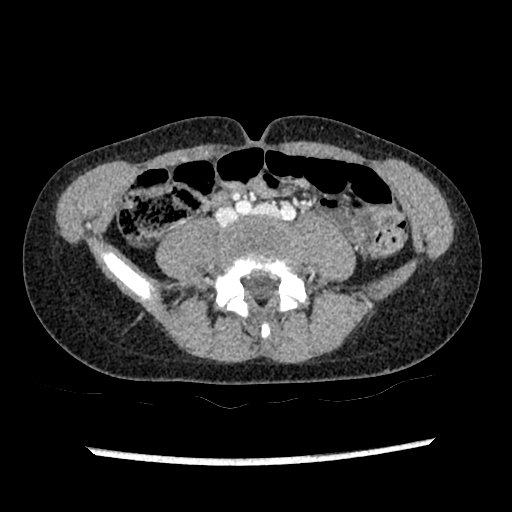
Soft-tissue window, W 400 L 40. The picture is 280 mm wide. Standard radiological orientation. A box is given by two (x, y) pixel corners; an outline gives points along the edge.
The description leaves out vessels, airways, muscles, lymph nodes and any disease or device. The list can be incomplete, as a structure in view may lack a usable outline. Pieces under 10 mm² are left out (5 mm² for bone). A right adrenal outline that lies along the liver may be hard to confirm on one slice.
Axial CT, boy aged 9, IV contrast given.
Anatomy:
Small intestine: outline (247, 146) (272, 147) (294, 154) (366, 164) (385, 180) (403, 213) (384, 224) (361, 251) (356, 250) (343, 232) (318, 209) (316, 197) (304, 189) (290, 190) (285, 197) (265, 198) (250, 190) (232, 191) (222, 204) (202, 214) (200, 211) (217, 186) (216, 158)
Large intestine: outline (198, 159) (210, 160) (215, 176) (213, 191) (199, 210) (172, 227) (149, 247) (139, 248) (127, 243) (117, 227) (117, 207) (120, 196) (133, 179) (144, 168) (172, 166); outline (402, 216) (407, 220) (410, 236) (407, 244) (400, 251) (382, 257) (367, 257) (362, 255) (362, 253) (378, 236) (386, 225) (390, 224)
Bones: outline (110, 253) (121, 260) (149, 284) (149, 295) (147, 297) (142, 297) (136, 293) (108, 267) (104, 260) (104, 256); outline (245, 259) (250, 259) (259, 264) (276, 261) (282, 262) (303, 283) (305, 298) (299, 301) (293, 308) (281, 309) (278, 291) (281, 281) (280, 277) (262, 267) (257, 267) (243, 275) (239, 280) (243, 287) (243, 298) (247, 307) (246, 314) (241, 315) (225, 305) (220, 305) (216, 300) (216, 282) (218, 278) (226, 274) (236, 261); (262, 325)-(269, 336)
Skin surface: outline (299, 115) (343, 122) (410, 150) (439, 169) (464, 198) (477, 229) (481, 273) (471, 309) (446, 343) (419, 363) (381, 376) (308, 383) (230, 385) (140, 381) (107, 375) (82, 363) (53, 339) (30, 303) (22, 256) (34, 204) (45, 184) (62, 166) (96, 148) (179, 120) (224, 117) (251, 135) (257, 135) (280, 118)